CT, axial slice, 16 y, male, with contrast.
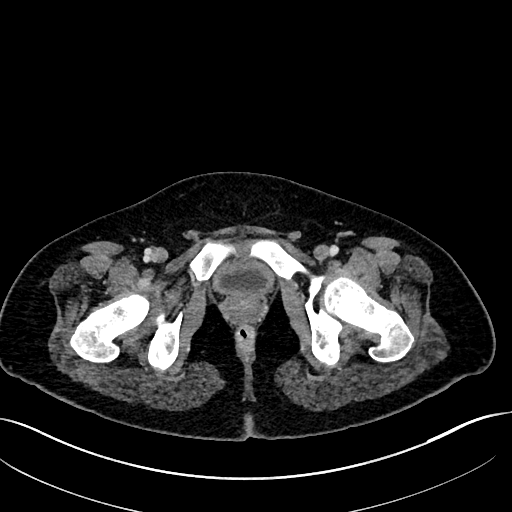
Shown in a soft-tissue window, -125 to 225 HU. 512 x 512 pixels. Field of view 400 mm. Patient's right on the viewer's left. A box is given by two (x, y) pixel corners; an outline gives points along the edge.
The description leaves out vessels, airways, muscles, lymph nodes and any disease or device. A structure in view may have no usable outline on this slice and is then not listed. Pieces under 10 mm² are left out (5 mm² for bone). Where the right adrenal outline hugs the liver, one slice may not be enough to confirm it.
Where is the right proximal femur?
Outline (132, 295) (139, 295) (144, 298) (148, 303) (148, 308) (139, 323) (111, 338) (111, 343) (119, 349) (118, 354) (112, 360) (106, 362) (91, 361) (78, 354) (71, 344) (71, 339) (79, 325) (93, 312); 17.7 cm².
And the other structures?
Urinary bladder: (212, 259)-(274, 298); 12.2 cm²
Rectum: (235, 325)-(253, 344); 1.9 cm²
Left proximal femur: outline (340, 277) (354, 281) (370, 299) (399, 316) (413, 337) (411, 345) (401, 357) (390, 361) (375, 359) (370, 355) (369, 350) (371, 347) (381, 345) (381, 335) (377, 331) (347, 321) (326, 308) (324, 293) (328, 286); 21.2 cm²
Other bones: (148, 313)-(182, 369); outline (208, 243) (219, 244) (230, 249) (216, 266) (210, 276) (207, 279) (199, 280) (196, 277) (190, 264) (203, 247); outline (262, 241) (276, 243) (286, 253) (297, 261) (304, 268) (304, 271) (296, 270) (289, 279) (278, 275) (266, 261) (256, 255) (253, 255) (251, 252) (252, 247) (256, 243); outline (319, 277) (323, 278) (319, 289) (311, 301) (312, 309) (316, 314) (318, 314) (321, 309) (323, 310) (341, 325) (341, 329) (337, 335) (339, 356) (337, 361) (333, 364) (328, 364) (318, 359) (312, 352) (311, 348) (311, 327) (305, 305) (310, 298) (310, 287) (312, 280)
Skin surface: outline (212, 172) (252, 172) (284, 178) (394, 218) (440, 246) (463, 271) (489, 315) (495, 336) (495, 349) (489, 364) (444, 391) (374, 423) (303, 439) (242, 441) (184, 439) (121, 425) (77, 409) (0, 368) (1, 301) (20, 271) (39, 250) (57, 238) (131, 206) (171, 184)